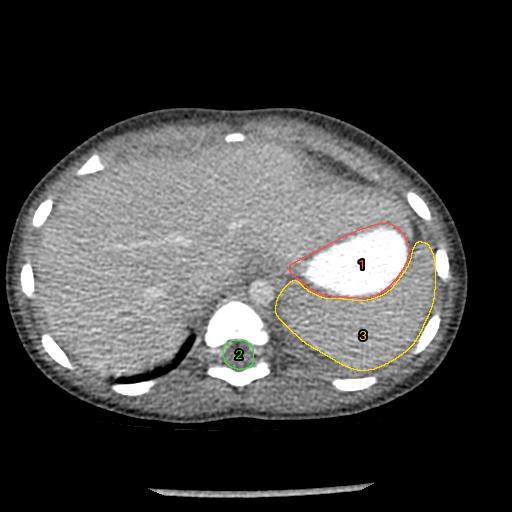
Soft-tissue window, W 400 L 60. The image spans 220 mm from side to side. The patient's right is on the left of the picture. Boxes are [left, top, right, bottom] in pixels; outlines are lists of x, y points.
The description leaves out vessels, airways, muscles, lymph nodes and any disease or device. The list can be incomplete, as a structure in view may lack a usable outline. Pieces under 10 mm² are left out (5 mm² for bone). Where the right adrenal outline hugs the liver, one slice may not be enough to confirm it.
Axial CT, girl, 3 years old, IV and oral contrast given.
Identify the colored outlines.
1: stomach
2: vertebral canal
3: spleen
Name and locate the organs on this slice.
| Organ or tissue | Where |
|---|---|
| Vertebral canal | [223, 340, 253, 369] |
| Liver | outline 252,141 274,142 287,148 309,180 320,188 348,196 373,194 394,200 404,211 412,235 409,236 393,222 373,221 278,268 258,259 249,261 200,312 173,352 153,367 110,374 92,369 67,353 48,327 35,279 38,246 59,203 86,180 116,164 136,159 189,158; area 86.3 cm² |
| Spleen | outline 418,241 427,243 434,257 433,303 414,343 388,363 368,370 342,365 302,341 276,315 277,297 292,280 325,298 366,300 385,293 405,270; area 19.5 cm² |
| Stomach | outline 378,223 394,225 404,234 408,244 403,269 380,293 363,298 323,295 311,290 290,273 289,265 300,258 347,234; area 11.4 cm² |
| Bone | [20, 263, 34, 296]; [33, 199, 52, 226]; [42, 334, 71, 368]; [78, 155, 103, 174]; [113, 381, 153, 395]; [205, 301, 267, 348]; outline 260,362 264,362 267,365 269,372 266,375 253,379 249,383 241,386 231,384 224,379 214,377 208,373 211,367 226,367 234,371 240,372 251,367 255,367; [226, 133, 244, 141]; [333, 377, 375, 390]; [407, 192, 430, 219]; [414, 315, 439, 353]; [435, 249, 448, 278] |
| Body surface (skin) | outline 178,107 285,107 326,114 370,134 426,180 447,208 459,234 466,263 467,287 463,314 451,346 425,380 386,404 343,417 305,421 232,419 209,423 168,423 127,417 96,407 65,391 38,368 18,336 1,287 1,280 4,281 1,266 24,201 54,165 94,134 139,114 |